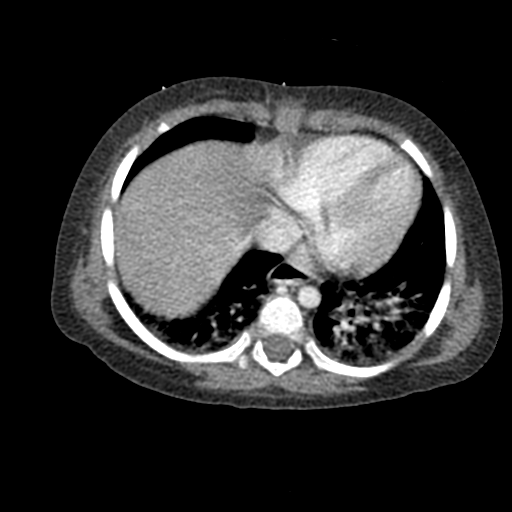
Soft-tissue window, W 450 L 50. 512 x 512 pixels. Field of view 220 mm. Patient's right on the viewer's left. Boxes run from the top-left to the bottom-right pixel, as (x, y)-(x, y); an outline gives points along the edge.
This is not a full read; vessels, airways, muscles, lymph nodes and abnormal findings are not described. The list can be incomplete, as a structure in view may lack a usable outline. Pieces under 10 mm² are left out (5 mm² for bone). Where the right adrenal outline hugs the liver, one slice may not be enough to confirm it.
Axial CT, female under 2 years old, contrast-enhanced.
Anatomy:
- Liver: outline (200, 141) (255, 142) (258, 147) (254, 165) (267, 188) (269, 207) (245, 249) (196, 308) (180, 315) (159, 314) (141, 305) (120, 275) (115, 250) (116, 217) (125, 191) (147, 167)
- Right lung: outline (199, 116) (217, 116) (245, 122) (254, 128) (254, 137) (244, 143) (218, 139) (199, 140) (189, 143) (154, 160) (128, 181) (128, 175) (137, 158) (160, 135) (190, 118); outline (251, 249) (278, 254) (291, 269) (290, 276) (269, 281) (267, 291) (260, 297) (255, 317) (241, 328) (222, 329) (214, 324) (209, 337) (200, 344) (171, 341) (164, 333) (162, 323) (182, 320) (196, 314) (216, 293) (241, 257)
- Heart: outline (289, 132) (374, 137) (399, 148) (414, 165) (421, 180) (417, 209) (392, 254) (373, 271) (358, 277) (323, 279) (290, 257) (259, 243) (258, 233) (272, 212) (274, 197) (258, 169) (257, 155) (264, 144)
- Vertebral canal: (266, 335)-(291, 360)
- Esophagus: outline (285, 260) (311, 274) (314, 278) (298, 285) (280, 285) (270, 283) (267, 280) (268, 274) (277, 265)
- Left lung: outline (424, 177) (433, 186) (443, 212) (443, 281) (426, 321) (413, 338) (403, 346) (368, 356) (358, 346) (356, 331) (359, 326) (372, 323) (376, 316) (365, 313) (369, 308) (347, 288) (346, 283) (373, 273) (396, 251) (418, 210)
- Bone: outline (107, 209) (111, 212) (113, 226) (113, 256) (110, 265) (107, 263) (102, 253) (101, 247) (101, 222) (103, 214); outline (109, 282) (113, 283) (118, 289) (127, 306) (139, 322) (155, 338) (176, 352) (193, 357) (219, 352) (233, 345) (245, 332) (249, 335) (249, 342) (231, 361) (180, 361) (168, 357) (150, 346) (127, 323) (112, 299) (108, 288); (111, 147)-(137, 199); outline (258, 341) (261, 343) (262, 350) (269, 362) (286, 364) (296, 350) (299, 351) (301, 358) (296, 365) (285, 370) (279, 375) (274, 375) (253, 356) (253, 351); outline (278, 297) (287, 297) (297, 307) (301, 316) (301, 325) (296, 331) (292, 331) (288, 334) (277, 331) (271, 332) (260, 321) (262, 310) (267, 303); outline (311, 340) (326, 357) (347, 366) (358, 368) (370, 368) (385, 364) (390, 365) (382, 371) (373, 375) (363, 377) (336, 373) (320, 367) (316, 364) (306, 347) (306, 345); outline (406, 140) (409, 140) (423, 156) (429, 166) (431, 175) (428, 175) (414, 158) (401, 146); outline (447, 283) (449, 284) (450, 290) (446, 310) (433, 331) (427, 335) (425, 332) (426, 324) (442, 288); (445, 208)-(456, 265)
- Body surface (skin): outline (214, 76) (375, 90) (414, 106) (444, 132) (463, 158) (477, 187) (495, 241) (501, 272) (499, 331) (489, 356) (474, 373) (442, 387) (364, 405) (301, 410) (252, 409) (188, 401) (143, 387) (111, 369) (63, 332) (51, 305) (54, 257) (64, 211) (87, 158) (110, 126) (138, 101) (179, 82)